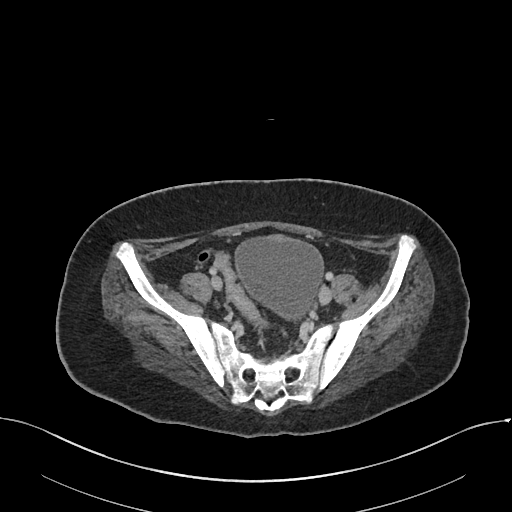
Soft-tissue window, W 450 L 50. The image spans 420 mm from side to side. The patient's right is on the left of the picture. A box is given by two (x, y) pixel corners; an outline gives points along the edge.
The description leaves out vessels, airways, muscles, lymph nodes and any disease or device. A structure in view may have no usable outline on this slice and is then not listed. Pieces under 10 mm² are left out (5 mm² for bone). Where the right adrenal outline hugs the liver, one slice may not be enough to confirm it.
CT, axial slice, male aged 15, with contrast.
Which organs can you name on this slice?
Large intestine and urinary bladder.
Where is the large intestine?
Outline (204, 249) (219, 249) (229, 253) (231, 266) (245, 293) (256, 306) (261, 316) (271, 324) (268, 329) (258, 329) (251, 325) (240, 314) (236, 307) (227, 301) (224, 277) (223, 274) (214, 266) (214, 255) (212, 254) (205, 262) (199, 263) (196, 260) (197, 255).
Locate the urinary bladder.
Outline (271, 234) (307, 242) (318, 250) (323, 259) (323, 274) (313, 305) (298, 321) (286, 319) (255, 300) (236, 271) (237, 246) (250, 238).
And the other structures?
- Bones: outline (124, 243) (132, 248) (137, 262) (150, 285) (165, 302) (183, 314) (197, 316) (204, 320) (214, 343) (215, 356) (224, 372) (222, 386) (213, 378) (184, 329) (171, 316) (144, 299) (136, 289) (116, 254); outline (403, 236) (410, 238) (414, 247) (398, 290) (362, 328) (345, 362) (323, 388) (320, 388) (319, 378) (310, 389) (309, 401) (289, 398) (273, 410) (260, 409) (255, 404) (257, 399) (268, 406) (272, 404) (263, 398) (258, 388) (246, 401) (232, 400) (234, 388) (227, 380) (228, 372) (220, 358) (213, 323) (231, 332) (240, 353) (248, 354) (263, 365) (300, 354) (317, 330) (330, 326) (330, 335) (321, 352) (318, 368) (321, 371) (339, 325) (365, 313) (382, 294) with a hole (288, 366) (300, 369) (300, 376) (292, 385) (283, 379) (283, 371) with a hole (247, 367) (256, 372) (255, 382) (241, 378)
- Skin surface: outline (281, 178) (333, 180) (390, 194) (417, 206) (441, 227) (459, 258) (469, 299) (467, 338) (459, 364) (446, 382) (418, 399) (344, 429) (314, 435) (242, 437) (153, 421) (83, 389) (71, 378) (56, 345) (56, 312) (72, 252) (97, 218) (123, 202) (172, 186) (216, 180)